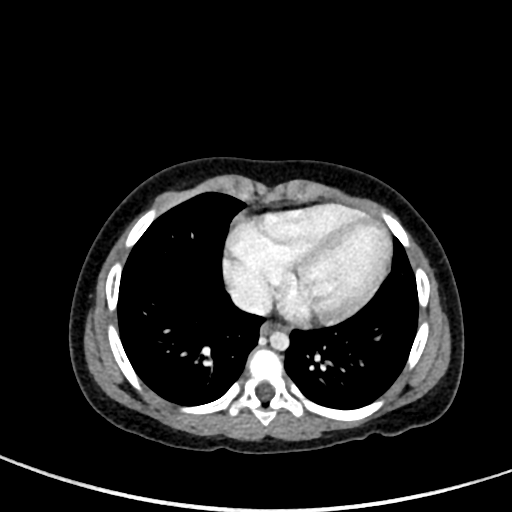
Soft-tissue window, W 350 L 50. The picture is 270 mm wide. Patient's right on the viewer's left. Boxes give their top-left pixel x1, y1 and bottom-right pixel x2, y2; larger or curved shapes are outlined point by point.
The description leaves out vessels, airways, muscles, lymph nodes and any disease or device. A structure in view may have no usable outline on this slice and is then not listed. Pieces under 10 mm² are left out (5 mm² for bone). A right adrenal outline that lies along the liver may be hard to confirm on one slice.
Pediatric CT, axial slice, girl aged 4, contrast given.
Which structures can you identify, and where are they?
[{"structure": "right lung", "location": ["outline [211, 192, 230, 196, 243, 204, 227, 224, 221, 246, 221, 287, 237, 309, 258, 316, 262, 321, 257, 329, 257, 340, 245, 356, 241, 371, 225, 392, 216, 399, 187, 405, 171, 401, 155, 391, 134, 368, 120, 334, 120, 283, 130, 254, 152, 223, 173, 208] with a hole [204, 343, 212, 348, 214, 358, 214, 372, 208, 386, 205, 383, 209, 369, 192, 363]"]},
{"structure": "heart", "location": ["outline [326, 203, 357, 208, 377, 219, 389, 233, 391, 262, 369, 299, 344, 319, 315, 328, 300, 327, 280, 317, 251, 313, 239, 307, 228, 294, 222, 276, 224, 248, 236, 216, 245, 210, 262, 215]"]},
{"structure": "spinal canal", "location": ["x1=255 y1=383 x2=274 y2=401"]},
{"structure": "esophagus", "location": ["x1=260 y1=321 x2=289 y2=336"]},
{"structure": "left lung", "location": ["outline [396, 240, 403, 247, 417, 292, 417, 325, 407, 359, 388, 388, 365, 405, 340, 409, 317, 403, 301, 391, 286, 371, 290, 335, 294, 330, 335, 326, 362, 309, 392, 269] with a hole [316, 351, 333, 363, 324, 372, 318, 368, 308, 369]"]},
{"structure": "bones", "location": ["x1=106 y1=264 x2=120 y2=309", "outline [111, 326, 115, 330, 123, 351, 135, 374, 139, 386, 138, 388, 134, 386, 126, 377, 114, 357, 108, 336]", "outline [151, 211, 153, 211, 154, 216, 148, 226, 134, 243, 131, 245, 127, 245, 126, 241, 132, 228, 143, 216]", "outline [235, 383, 238, 386, 238, 391, 224, 408, 208, 413, 191, 413, 184, 410, 185, 408, 201, 406, 219, 399]", "outline [260, 350, 269, 351, 277, 357, 281, 366, 280, 377, 284, 383, 285, 390, 300, 404, 302, 410, 300, 415, 295, 415, 285, 407, 274, 409, 270, 405, 275, 395, 275, 387, 267, 379, 260, 380, 254, 387, 255, 396, 259, 401, 259, 405, 255, 409, 261, 412, 275, 412, 275, 415, 266, 425, 257, 417, 252, 409, 246, 405, 239, 406, 236, 409, 237, 412, 234, 415, 231, 414, 230, 409, 239, 403, 245, 393, 246, 383, 253, 377, 250, 363, 254, 355]", "x1=291 y1=385 x2=302 y2=397", "outline [303, 400, 306, 400, 318, 406, 335, 410, 356, 410, 376, 402, 381, 402, 381, 404, 369, 415, 360, 419, 339, 420, 327, 417, 310, 410, 306, 407]", "x1=383 y1=214 x2=408 y2=245", "outline [423, 324, 427, 325, 427, 338, 417, 361, 414, 365, 410, 366, 410, 352, 416, 335]", "x1=416 y1=269 x2=429 y2=305"]},
{"structure": "skin surface", "location": ["outline [207, 157, 306, 159, 336, 163, 374, 176, 409, 202, 441, 244, 461, 305, 464, 331, 461, 377, 455, 396, 442, 415, 426, 425, 397, 435, 372, 437, 312, 452, 257, 455, 191, 451, 155, 443, 119, 429, 92, 407, 76, 380, 68, 341, 72, 299, 86, 255, 105, 221, 137, 186, 165, 168]"]}]